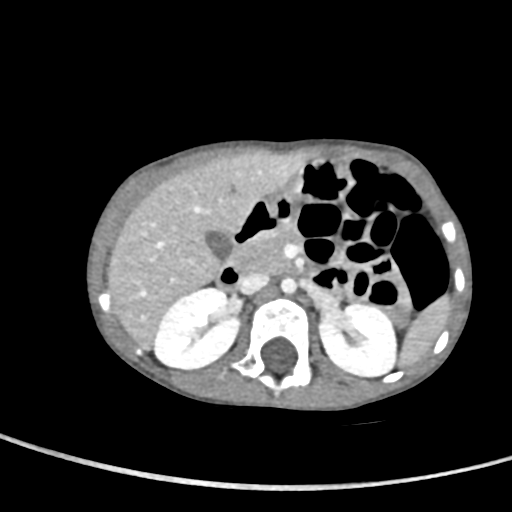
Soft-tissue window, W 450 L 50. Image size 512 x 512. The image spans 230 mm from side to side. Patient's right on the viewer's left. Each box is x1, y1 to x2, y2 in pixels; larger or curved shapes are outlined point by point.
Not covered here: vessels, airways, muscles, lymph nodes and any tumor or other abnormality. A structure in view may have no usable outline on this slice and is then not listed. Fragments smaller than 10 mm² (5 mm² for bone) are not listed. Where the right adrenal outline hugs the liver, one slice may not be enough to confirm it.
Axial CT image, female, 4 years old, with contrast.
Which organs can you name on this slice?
Liver, right kidney, gallbladder, duodenum, pancreas, spinal canal, stomach, small intestine, left kidney, large intestine and spleen.
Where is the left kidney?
Outline [350, 304, 375, 307, 391, 323, 395, 335, 396, 358, 392, 368, 380, 376, 352, 374, 333, 363, 326, 353, 319, 332, 320, 323, 327, 321, 343, 331, 350, 331, 352, 328, 345, 313, 346, 307].
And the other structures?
Liver: outline [260, 153, 313, 154, 280, 185, 257, 197, 236, 229, 231, 231, 208, 225, 201, 230, 201, 241, 218, 263, 218, 269, 210, 280, 183, 293, 167, 306, 157, 323, 150, 348, 143, 349, 121, 323, 108, 287, 110, 261, 120, 230, 142, 197, 176, 174, 213, 158]
Right kidney: outline [205, 288, 218, 289, 225, 294, 224, 305, 216, 310, 213, 316, 218, 319, 237, 318, 238, 330, 235, 339, 220, 357, 202, 367, 184, 370, 162, 363, 154, 353, 154, 342, 163, 317, 180, 298]
Gallbladder: outline [207, 228, 216, 228, 222, 230, 232, 238, 233, 251, 227, 261, 221, 261, 209, 250, 203, 236, 204, 230]
Duodenum: outline [227, 263, 231, 264, 237, 270, 243, 273, 243, 277, 238, 288, 231, 292, 225, 291, 219, 287, 215, 281, 221, 266]; outline [285, 185, 290, 185, 292, 187, 293, 193, 300, 202, 293, 219, 288, 223, 279, 224, 274, 229, 263, 231, 241, 244, 237, 244, 234, 236, 245, 221, 254, 203, 257, 200, 268, 197, 277, 189]; x1=310 y1=272 x2=333 y2=291
Pancreas: outline [282, 225, 290, 225, 293, 227, 302, 239, 300, 245, 288, 242, 283, 247, 283, 251, 290, 263, 288, 270, 280, 273, 246, 272, 232, 263, 231, 259, 237, 248, 262, 234, 276, 230]; x1=387 y1=304 x2=409 y2=329
Spinal canal: outline [277, 337, 285, 338, 288, 340, 294, 347, 296, 353, 296, 361, 293, 367, 283, 372, 273, 372, 269, 370, 261, 356, 262, 346, 267, 341]
Stomach: outline [325, 157, 339, 159, 348, 172, 350, 183, 341, 199, 337, 201, 319, 201, 299, 196, 295, 192, 295, 180, 301, 166, 313, 160]
Small intestine: outline [305, 202, 339, 203, 352, 215, 366, 221, 391, 212, 397, 223, 386, 253, 403, 285, 408, 303, 397, 302, 384, 310, 377, 305, 346, 301, 335, 295, 334, 281, 325, 273, 310, 268, 302, 253, 304, 237, 295, 220]
Large intestine: outline [344, 156, 383, 164, 406, 178, 417, 191, 441, 237, 450, 263, 451, 286, 417, 314, 412, 311, 407, 290, 389, 253, 398, 230, 398, 217, 393, 211, 384, 210, 365, 219, 344, 205, 342, 200, 353, 182]
Spleen: outline [446, 294, 449, 297, 450, 309, 442, 330, 433, 344, 418, 360, 406, 367, 400, 367, 398, 360, 410, 326, 425, 309]
Bones: x1=99 y1=293 x2=110 y2=310; outline [278, 299, 287, 299, 305, 312, 310, 373, 309, 381, 305, 385, 291, 385, 279, 390, 266, 385, 259, 378, 269, 376, 274, 384, 279, 386, 287, 376, 293, 374, 298, 352, 286, 337, 274, 336, 261, 346, 260, 357, 264, 368, 256, 377, 244, 375, 232, 366, 247, 354, 256, 311, 262, 305]; x1=383 y1=371 x2=403 y2=382; x1=434 y1=331 x2=448 y2=353; x1=442 y1=222 x2=455 y2=241; x1=455 y1=269 x2=464 y2=291
Skin surface: outline [310, 138, 348, 139, 403, 150, 424, 166, 455, 212, 469, 252, 471, 300, 463, 329, 440, 366, 416, 385, 373, 403, 341, 411, 302, 411, 207, 405, 160, 385, 124, 361, 100, 333, 90, 309, 86, 286, 86, 264, 92, 234, 102, 210, 120, 184, 155, 160, 201, 144, 233, 139]